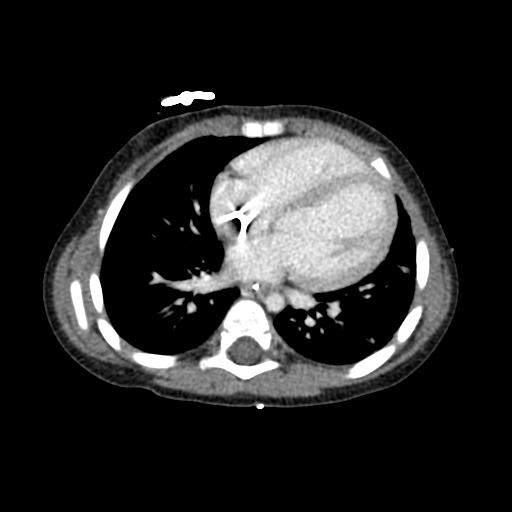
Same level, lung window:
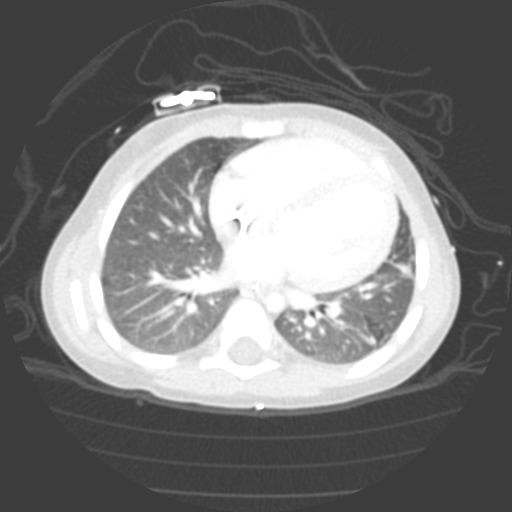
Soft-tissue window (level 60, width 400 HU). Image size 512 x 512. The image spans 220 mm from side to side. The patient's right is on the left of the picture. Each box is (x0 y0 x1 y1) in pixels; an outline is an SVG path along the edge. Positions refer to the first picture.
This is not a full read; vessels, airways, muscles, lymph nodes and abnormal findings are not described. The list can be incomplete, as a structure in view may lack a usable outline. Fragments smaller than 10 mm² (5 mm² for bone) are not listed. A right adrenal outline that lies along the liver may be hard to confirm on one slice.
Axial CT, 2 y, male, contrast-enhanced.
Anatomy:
- Right lung: outline M207 136L255 141L230 157L215 174L209 187L207 214L221 246V259L213 269L201 265L187 267L185 271L189 276L182 279H173L151 269L145 285H160L172 291L175 297L148 317H155V321L160 322L178 308L182 309L169 329L175 332L186 317L200 312L199 298L213 306L220 299L214 294L223 290H235L237 294L215 327L196 345L173 352L149 351L122 336L108 313L101 279L106 247L132 191L171 154Z with a hole M196 174L194 194L202 207L200 218L193 213L187 198V187Z with a hole M190 216L202 232L200 237L194 236L187 227Z; about 31.9 cm² on this slice
- Heart: outline M288 136L322 137L341 143L373 169L393 194L396 220L384 256L370 272L344 286L323 291L288 292L257 278L234 279L226 268V251L210 214L214 181L239 154Z; about 42.8 cm² on this slice
- Spinal canal: (230 337 260 365)
- Esophagus: (243 281 268 299)
- Left lung: outline M403 212L409 219V230L413 239V248L415 251L412 256L415 263V269L413 273L409 264L395 263L394 265L403 276L413 280V292L403 318L390 337L382 345L372 349L362 357L354 361H346L343 363H334L332 361L318 359L311 355H305L291 345L274 324V321L284 311H298L301 313L302 317L300 322L292 312L288 311L285 316L290 322L296 324V330L299 332L303 329L304 330L302 337L307 340L312 339V329H317L321 336L326 333L323 325L324 322L329 323L339 332L351 327L340 318V315L344 312L342 307V298H347L350 295V290L358 292L359 296L363 300H368L373 295L371 291L378 284L375 281L364 282V279L373 274L381 264L386 261L398 229L400 215Z; about 12.9 cm² on this slice
- Skeleton: (70 281 87 329); (89 274 102 311); (98 319 119 349); outline M128 184L129 189L111 226V229L109 231L103 247L101 248L99 238L104 217L112 201L120 191Z; (133 353 174 368); outline M242 300H250L262 309L269 327L264 332L265 334H270L269 346L265 349L252 336L241 335L226 348L225 356L233 363L242 366H254L267 360L277 364L272 369L246 379L220 367L206 366L202 368L200 366L203 360L219 353L221 349V333L227 331L224 327V321L230 310Z; (245 123 275 135); outline M391 345L394 346L393 352L383 363L375 369L359 377L348 376L350 370L356 364L376 352Z; (371 158 389 178); (397 306 421 342); (416 241 429 288)
- Outer skin contour: outline M220 103L303 104L336 110L378 130L410 162L450 245L457 269V302L439 343L407 377L379 391L329 404L303 407L221 406L171 399L109 383L82 367L62 347L49 324L43 301L44 271L60 233L107 162L136 133L156 121L209 109Z